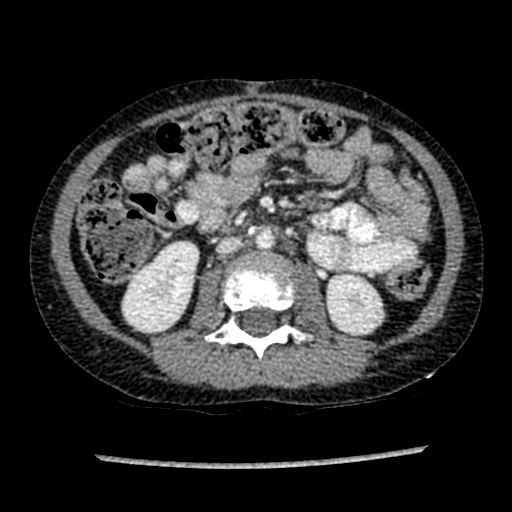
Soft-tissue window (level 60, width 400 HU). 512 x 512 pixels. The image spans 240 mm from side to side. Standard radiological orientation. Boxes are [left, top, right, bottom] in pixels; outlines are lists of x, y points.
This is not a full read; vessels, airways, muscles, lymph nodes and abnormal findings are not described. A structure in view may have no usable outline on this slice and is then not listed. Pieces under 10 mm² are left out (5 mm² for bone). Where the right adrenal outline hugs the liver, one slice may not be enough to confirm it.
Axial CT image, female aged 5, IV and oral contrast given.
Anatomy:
- Large intestine: outline 99,178 114,180 126,195 151,196 173,208 181,217 180,225 166,235 151,257 118,282 108,283 97,277 84,256 79,239 77,200 81,192; outline 246,101 322,110 340,118 344,127 336,138 324,145 292,143 249,150 229,158 222,165 209,168 171,155 151,143 154,130 164,120 213,106; [385, 257, 428, 302]; 37.2 cm²
- Right kidney: outline 178,241 191,242 198,248 193,286 187,306 176,322 164,331 149,333 136,329 125,320 121,311 128,282 140,266 148,263 168,244; 10.9 cm²
- Small intestine: outline 362,125 375,139 389,142 418,171 434,202 423,247 380,276 329,272 305,258 309,224 341,198 342,190 306,167 280,157 269,162 258,188 230,226 220,233 196,232 170,202 150,193 131,190 124,184 130,163 141,156 157,155 213,172 256,152 289,145 317,146 342,141; 47.1 cm²
- Left kidney: outline 341,273 361,276 375,289 381,298 384,316 381,324 374,330 363,335 353,336 339,330 331,322 327,306 327,287 330,280; 6.3 cm²
- Bones: outline 231,321 248,335 255,338 265,337 274,330 284,325 289,326 310,337 306,337 297,343 297,340 290,332 287,334 285,342 274,342 267,345 260,357 249,344 243,342 232,343 230,341 227,341 222,344 217,341 206,340 206,336 214,333 222,326; [224, 270, 291, 310]
- Skin surface: outline 210,78 312,78 352,86 409,116 451,156 467,183 479,216 484,251 483,290 479,313 467,339 435,373 388,397 355,405 308,407 250,402 182,407 128,396 86,372 60,348 38,310 29,269 32,227 48,184 68,154 120,109 162,88